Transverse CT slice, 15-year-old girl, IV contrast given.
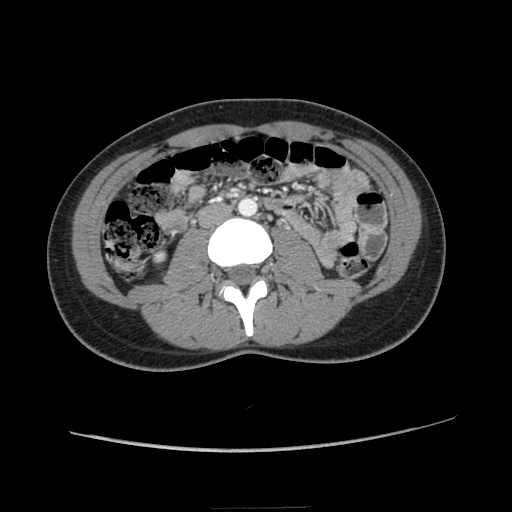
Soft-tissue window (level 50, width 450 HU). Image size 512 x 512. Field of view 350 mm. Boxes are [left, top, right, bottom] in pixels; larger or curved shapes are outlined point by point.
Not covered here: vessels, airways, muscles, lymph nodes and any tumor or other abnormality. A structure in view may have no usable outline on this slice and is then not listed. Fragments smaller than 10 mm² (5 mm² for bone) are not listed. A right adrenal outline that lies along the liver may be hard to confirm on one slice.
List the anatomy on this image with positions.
The small intestine is at outline 271,135 327,146 344,155 352,166 366,174 383,197 388,219 384,228 387,243 376,259 371,261 363,255 356,231 354,239 347,240 338,248 333,266 327,268 296,230 264,205 264,197 302,195 305,198 297,204 298,213 318,230 333,231 332,192 316,185 314,173 265,185 256,185 245,178 201,175 195,182 204,186 206,192 187,209 187,213 193,211 194,215 188,227 179,232 165,233 153,214 133,210 127,193 137,172 151,162 217,140; about 74.2 cm² on this slice. Large intestine at outline 117,198 124,199 134,214 146,213 154,217 160,227 160,238 156,246 139,254 143,262 140,274 128,279 121,277 112,269 103,252 102,220 104,211 108,203; [338, 241, 370, 278]; about 19.3 cm² on this slice. The right kidney is at [152, 250, 165, 263]. Skeleton at [208, 219, 272, 266]; outline 261,279 266,284 266,294 256,300 252,318 253,332 249,336 245,332 244,323 238,309 231,301 228,301 224,298 222,289 225,286 231,285 237,288 242,296 246,298 249,294 251,287. The outer skin contour is at outline 230,98 292,98 335,108 383,133 419,167 441,213 445,262 439,289 428,314 402,342 371,357 342,363 309,363 247,352 191,369 146,371 120,365 96,354 69,330 50,288 46,249 54,213 70,183 98,153 133,129 192,104.